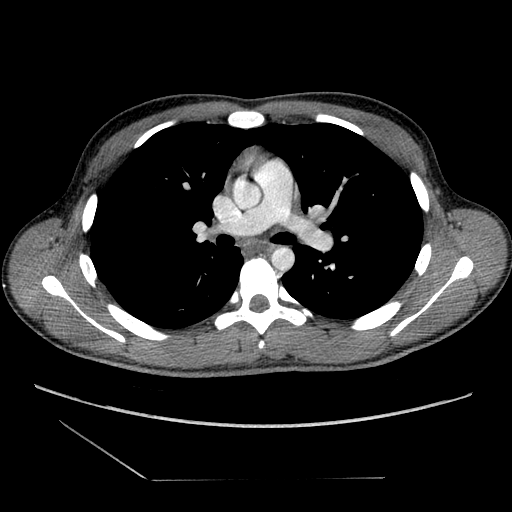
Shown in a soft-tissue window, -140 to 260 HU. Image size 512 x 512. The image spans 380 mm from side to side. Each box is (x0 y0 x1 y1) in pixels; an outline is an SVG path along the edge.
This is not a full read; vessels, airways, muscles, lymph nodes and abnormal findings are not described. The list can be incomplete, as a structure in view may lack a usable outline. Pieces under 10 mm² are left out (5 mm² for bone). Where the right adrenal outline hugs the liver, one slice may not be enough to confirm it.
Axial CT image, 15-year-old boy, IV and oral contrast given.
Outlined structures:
| Organ or tissue | Where |
|---|---|
| Spinal canal | (250 294 267 311) |
| Right lung | outline M190 122L223 124L246 131L261 128L260 142L254 140L244 147L227 168L223 186L211 200V221L207 223L198 219L191 226L194 240L199 244L207 241L216 245V239L222 234L231 237L243 262L234 289L216 311L181 327H159L126 310L98 276L92 260V225L100 196L132 153L161 130Z with a hole M182 181L190 184L192 189L189 192L181 187Z with a hole M203 271L207 275L202 276L196 288L197 278Z |
| Left lung | outline M269 124L340 126L383 153L409 181L421 211L423 228L419 251L407 277L378 307L357 317H329L303 305L284 286L282 277L296 261L295 244L276 243L273 238L280 232H288L295 237L296 244L322 254L329 252L336 244L335 236L331 228L324 229L322 225L338 205L346 184L359 174L343 175L327 205L314 203L304 208L292 168L283 157L264 145V128Z with a hole M344 234L350 238L341 242L339 238Z with a hole M330 261L336 263L333 272L323 268Z |
| Heart | outline M251 155L276 156L288 166L297 185L301 210V219L294 229L276 223L261 233L242 237L231 235L220 226L212 207L214 198L223 191L230 168Z |
| Esophagus | (254 243 271 257) |
| Bones | outline M50 275L57 279L68 296L83 313L102 327L120 334L124 338V341L121 342L117 340L93 325L65 298L58 295H53L47 291L41 282L46 276Z; (79 255 96 285); (82 195 96 230); outline M110 305H114L134 318L143 322L154 331L164 335L165 337L160 340L148 339L131 332L112 316L108 308Z; outline M166 122L172 123L153 133L140 145L135 146L138 139L147 131Z; outline M257 258H262L268 263L276 276L277 287H282L295 301L284 300L278 296L277 302L283 307L302 313L305 309L311 315H307L305 321L300 325L283 318H277L262 333L245 320L235 321L219 329L215 323L216 319L222 314L236 312L241 307L240 276L242 267L246 262Z with a hole M257 293L264 295L270 306L261 313L252 312L248 308L251 297Z; (228 111 263 127); (232 292 238 302); outline M318 115H328L339 118L341 120H344L357 126L362 132L357 133L337 123L317 120L316 118Z; outline M393 302H396L399 305V307L397 311L382 324L370 329L363 330H358L353 327L357 321L366 314Z; outline M464 256L469 258L473 264V267L469 274L466 277L454 280L446 286L426 309L397 333L391 335V332L398 324L406 318L417 313L429 301L430 298L448 281L457 262L460 258Z; outline M413 173L421 180L426 189L429 203L428 208L426 210L420 205L414 188L412 186L411 175Z; (415 245 431 274) |
| Skin surface | outline M300 92L358 94L399 110L424 132L452 189L493 212L508 228L511 239L510 277L493 300L466 325L427 347L372 367L225 377H168L122 369L63 351L41 337L16 314L1 289V261L17 233L65 191L86 145L106 122L128 108L174 94L261 98Z |